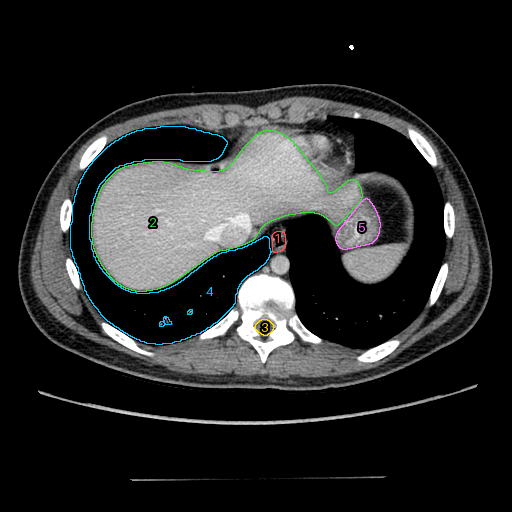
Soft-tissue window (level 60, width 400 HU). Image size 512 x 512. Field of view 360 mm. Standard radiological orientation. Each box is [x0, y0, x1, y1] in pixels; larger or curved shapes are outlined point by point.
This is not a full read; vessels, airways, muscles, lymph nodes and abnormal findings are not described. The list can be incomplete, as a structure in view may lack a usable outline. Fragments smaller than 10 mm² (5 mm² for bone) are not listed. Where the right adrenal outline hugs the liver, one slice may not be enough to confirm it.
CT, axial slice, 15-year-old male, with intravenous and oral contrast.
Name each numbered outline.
1: esophagus
2: liver
3: spinal canal
4: right lung
5: stomach
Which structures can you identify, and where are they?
Spinal canal: outline 261,319 267,319 273,324 274,327 272,331 267,335 261,334 254,327 255,324
Right lung: outline 160,126 195,128 222,136 227,144 222,154 211,161 145,159 120,165 105,178 97,189 89,216 91,248 102,270 122,288 148,293 168,288 213,256 246,246 263,236 269,238 271,252 266,262 241,282 235,303 217,322 180,341 155,344 123,332 107,321 93,305 84,290 70,249 70,224 76,189 92,161 122,136
Left lung: outline 334,118 368,120 402,135 429,165 443,202 443,255 425,303 402,329 369,347 352,347 321,337 302,322 296,310 296,293 286,252 288,227 313,217 327,230 345,274 362,286 377,286 396,273 416,239 416,207 406,186 398,177 382,169 357,169 356,135
Heart: outline 294,130 316,130 338,138 344,144 348,153 349,162 346,170 339,175 333,176 324,172 291,135 291,132
Esophagus: outline 276,231 284,232 285,246 282,250 273,252 271,237 272,234
Liver: outline 268,129 280,132 294,142 319,173 329,192 347,180 358,182 362,197 338,225 313,212 285,215 266,223 253,240 217,251 176,280 157,289 131,290 109,276 94,251 91,222 98,193 116,170 152,161 169,162 194,170 222,170 256,134
Spleen: outline 387,244 403,244 407,248 398,265 385,279 372,284 365,284 354,279 345,270 341,260 345,253 357,249
Stomach: outline 365,198 369,199 372,203 379,217 380,227 377,238 369,244 342,249 336,243 336,233 359,203
Bones: outline 66,200 68,200 71,204 71,215 69,225 65,230 63,230 60,224 60,210 63,203; outline 68,259 72,262 77,271 79,280 78,287 76,287 72,283 68,274 66,268 66,261; outline 102,137 105,138 105,143 101,150 84,167 80,167 80,161 84,152 90,145; outline 104,323 127,336 141,350 151,354 148,355 137,352 120,343 104,330 102,326; outline 232,311 236,311 238,313 237,318 223,333 209,338 201,337 201,335 204,332 215,326 222,320 225,319 224,320 226,321 227,316; outline 249,309 257,310 261,313 261,315 252,324 257,332 257,334 252,337 254,340 263,343 271,341 273,339 270,334 276,328 276,322 282,320 285,320 286,328 293,335 293,339 289,343 275,347 267,355 265,361 263,362 257,350 247,340 244,339 237,330 242,324 241,317 245,312 244,311 247,311; outline 261,274 279,278 288,284 293,294 293,300 289,307 286,306 286,302 284,300 279,301 273,298 265,299 259,305 255,304 252,307 248,305 242,306 240,304 238,296 243,284 249,278; outline 294,316 297,317 297,319 305,329 319,338 318,342 315,343 303,339 292,328 289,324 289,321; outline 389,341 396,341 398,344 390,353 382,358 371,362 365,362 358,359 361,355 372,348 375,348; outline 410,130 419,134 429,144 435,155 435,164 430,163 414,144 409,134; outline 445,264 447,266 446,278 437,298 432,303 432,288 442,266; outline 446,204 449,204 451,206 454,215 454,228 453,233 450,236 446,233 444,228 444,209
Skin surface: outline 296,84 342,84 385,96 427,123 459,161 477,199 491,254 489,297 478,320 462,337 415,365 371,383 345,389 292,393 275,389 213,391 151,383 67,351 41,332 31,319 20,292 20,245 42,183 64,151 85,130 119,108 155,96 186,91 260,90